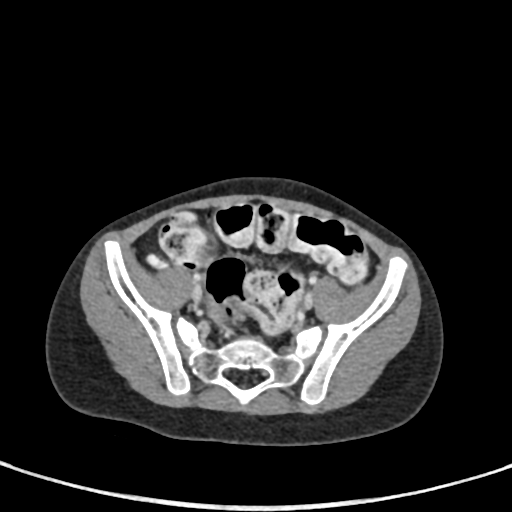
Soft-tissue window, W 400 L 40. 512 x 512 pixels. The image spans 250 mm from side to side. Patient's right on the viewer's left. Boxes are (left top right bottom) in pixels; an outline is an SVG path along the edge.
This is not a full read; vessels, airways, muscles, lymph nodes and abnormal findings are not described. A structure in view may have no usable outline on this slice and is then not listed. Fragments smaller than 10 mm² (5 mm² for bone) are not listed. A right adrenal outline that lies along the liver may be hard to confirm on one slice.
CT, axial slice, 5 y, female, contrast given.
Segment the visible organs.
The large intestine is at outline M259 201L269 202L288 212L343 221L348 229L365 240L369 257L366 277L358 283L348 284L307 253L287 248L278 253H264L255 243L241 249L221 240L219 251L240 256L249 270L288 267L305 276V293L295 310L294 323L274 336L266 335L258 324L248 319L235 328L213 321L204 301L201 270L190 272L176 265L154 269L145 259L152 253L165 262L168 260L158 245V233L161 225L172 215L192 211L203 226L205 210Z. The bones are at outline M109 241L118 244L127 275L144 301L153 308L170 315V327L188 384V389L183 393L177 394L168 388L167 376L150 336L141 321L120 296L110 278L105 248Z; outline M180 319L195 328L200 344L215 349L250 340L260 342L276 354L294 352L297 348V336L304 330L315 327L320 330L321 339L315 350L303 360L305 367L295 384L288 389L267 387L244 403L226 387L219 384L208 385L192 373L186 358L191 349L177 330Z with a hole M232 365L241 368L262 367L269 372L270 377L253 388L243 390L221 375Z; outline M395 257L402 259L406 266L393 302L343 352L329 377L324 397L316 403L305 401L302 397L304 383L322 349L328 327L332 324H346L353 321L372 304L384 284L390 261Z. Skin surface: outline M249 176L292 179L328 192L395 233L419 258L439 304L443 354L431 394L420 410L402 425L369 437L313 446L267 447L185 441L134 425L84 415L70 407L56 391L45 355L48 316L58 286L83 245L110 222L143 206L210 182Z.